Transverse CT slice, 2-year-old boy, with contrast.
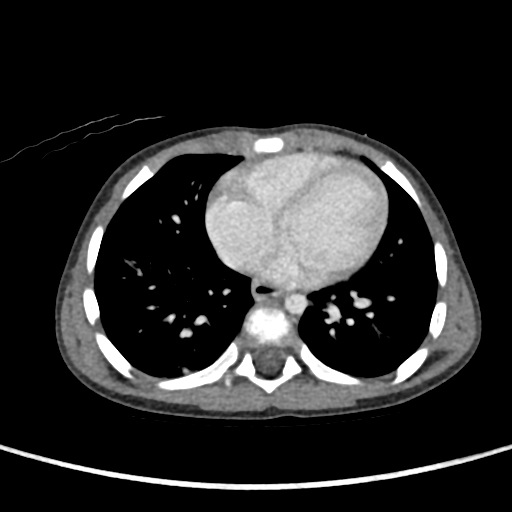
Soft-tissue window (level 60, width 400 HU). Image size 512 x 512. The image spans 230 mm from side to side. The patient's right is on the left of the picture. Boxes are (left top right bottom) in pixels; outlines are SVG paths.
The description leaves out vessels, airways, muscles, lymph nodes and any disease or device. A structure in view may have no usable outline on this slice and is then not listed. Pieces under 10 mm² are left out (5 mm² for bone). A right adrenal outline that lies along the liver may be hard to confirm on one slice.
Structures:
Spinal canal at (255 345 283 373). Right lung: outline M190 154L238 158L209 189L203 207V226L218 260L249 281L252 302L232 339L209 364L202 367L179 365L176 373L154 375L131 363L108 336L96 297V262L102 239L122 204L170 161Z with a hole M200 313H204L210 322L195 328L190 339H180L177 336L180 329Z. The left lung is at outline M376 170L390 178L417 207L433 248L436 284L429 323L419 344L393 369L372 375L325 363L303 339L300 322L306 311L316 305L313 294L346 284L374 259L382 263L376 253L388 227L390 197Z with a hole M351 288L374 299V323L381 332L379 336L369 320L350 305L347 293Z with a hole M331 292L338 296L336 302L342 312L356 320L352 327L344 324L338 327L336 341L328 335V327L322 321L324 315L319 309Z. Heart: outline M294 153H316L353 160L379 179L386 198L385 223L369 255L345 277L318 287H289L231 268L216 251L207 229L208 200L220 178L244 162Z. Esophagus at (251 283 284 297). The bones are at (83 289 99 323); (87 227 102 271); outline M97 334H101L104 336L129 364L130 367L128 372L130 377L124 375L116 369L107 359L98 345L96 340Z; (123 166 152 197); outline M232 343L236 346L237 349L236 358L216 380L198 386L183 389H166L159 385L161 382L182 378L211 366L222 356Z; outline M246 354H249L251 358V363L254 368V376L261 380L272 381L280 378L283 375V370L286 361L290 356L298 365L300 370L276 386L270 392H268L261 386L253 382L246 375H241L236 372V369L240 365Z; (247 309 288 341); (254 138 283 152); outline M303 345H305L309 352L323 365L332 370L349 376L358 382L353 384H344L328 381L318 377L311 370L301 356V350Z; outline M388 161L408 181L415 192L419 203L381 168Z; outline M421 349H425L427 351L426 356L421 364L409 376L395 383L394 382L397 377L398 368L408 358Z; (430 302 446 337); (435 243 446 285). Skin surface: outline M297 123L336 126L370 137L404 157L425 180L445 214L477 296L481 327L477 346L469 360L440 385L404 403L360 413L313 418L234 421L163 415L118 404L82 383L64 361L58 346L56 296L82 221L112 173L144 148L195 130Z.